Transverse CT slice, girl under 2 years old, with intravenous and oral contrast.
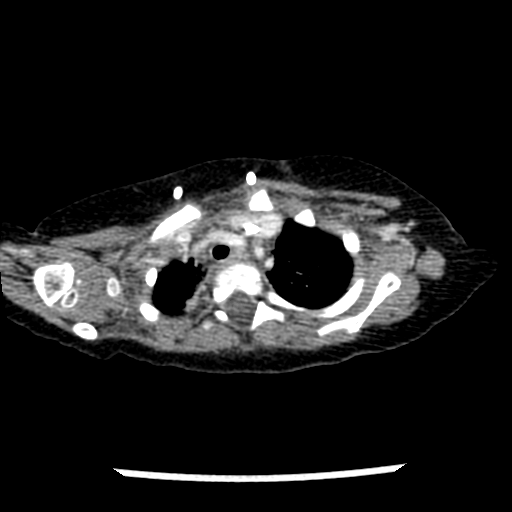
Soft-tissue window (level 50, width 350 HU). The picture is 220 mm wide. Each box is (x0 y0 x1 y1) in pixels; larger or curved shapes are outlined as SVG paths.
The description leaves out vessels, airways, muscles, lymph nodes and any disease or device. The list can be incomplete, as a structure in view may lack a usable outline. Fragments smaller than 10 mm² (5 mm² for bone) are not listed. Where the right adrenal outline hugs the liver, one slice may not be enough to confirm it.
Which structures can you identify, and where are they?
Right lung at (153 261 196 313). Vertebral canal at (225 292 254 323). Esophagus at (232 247 247 259). Left lung at outline M289 221L335 238L341 243L351 262L350 276L344 289L329 303L313 307L296 303L280 294L268 276L275 265L276 242Z. Bone at (34 263 76 307); (75 324 95 337); (106 278 122 298); (142 305 155 319); (147 270 155 283); outline M187 205L192 206L198 210L200 213L199 217L189 221L183 226L176 229L170 236L166 235L163 237H159L153 241L152 236L156 228L165 219Z; (214 264 259 302); (218 312 225 318); (249 190 272 210); (252 302 283 328); (270 294 298 307); (296 211 313 224); outline M388 273H391L398 278L400 281L398 288L387 295L373 309L356 331L350 332L343 327L334 329L321 335L318 332L321 328L328 324L356 316L362 312L369 305L381 278Z; outline M359 279L363 280L361 290L355 301L347 309L341 313L330 317L321 315L325 312L324 311L327 308L332 306L342 298Z; (344 234 357 250). The body surface (skin) is at outline M319 155L360 160L390 174L415 191L436 208L457 241L470 248L481 249L492 258L489 276L459 306L409 339L385 347L361 349L338 359L313 361L286 369L219 370L180 363L155 365L123 353L99 359L37 335L9 317L0 270L5 224L31 231L53 212L93 194L209 160L239 157L291 160Z.